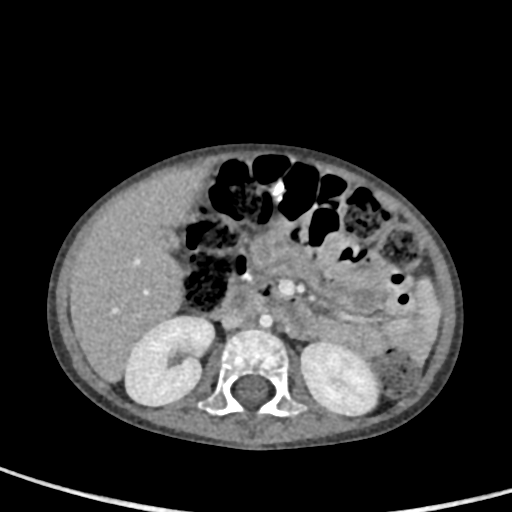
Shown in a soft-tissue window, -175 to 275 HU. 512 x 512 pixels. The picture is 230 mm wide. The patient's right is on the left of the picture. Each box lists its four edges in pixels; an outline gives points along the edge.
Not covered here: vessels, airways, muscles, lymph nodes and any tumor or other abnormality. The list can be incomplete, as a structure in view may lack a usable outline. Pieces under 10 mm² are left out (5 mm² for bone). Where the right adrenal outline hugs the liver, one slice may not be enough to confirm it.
Axial CT image, girl aged 3.
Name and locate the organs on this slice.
Spinal canal: left=235, top=375, right=268, bottom=406. The liver is at outline (199, 165) (210, 165) (211, 169) (193, 193) (182, 218) (173, 225) (157, 227) (151, 233) (152, 242) (177, 266) (179, 305) (175, 312) (137, 337) (127, 354) (121, 377) (115, 383) (108, 382) (89, 363) (72, 323) (70, 284) (77, 254) (99, 218) (125, 194) (166, 174). The gallbladder is at left=153, top=228, right=175, bottom=247. Duodenum: outline (265, 282) (275, 282) (276, 287) (283, 294) (298, 296) (303, 300) (317, 323) (317, 335) (313, 339) (301, 340) (295, 338) (279, 319) (269, 313) (261, 313) (251, 319) (244, 319) (236, 315) (222, 317) (226, 297) (235, 286) (241, 284) (257, 285). The small intestine is at outline (258, 152) (294, 154) (354, 180) (341, 200) (339, 223) (342, 233) (365, 245) (397, 270) (411, 275) (426, 275) (431, 279) (439, 300) (441, 319) (433, 346) (422, 365) (399, 344) (383, 345) (366, 361) (340, 345) (316, 339) (319, 325) (315, 309) (317, 306) (328, 308) (329, 305) (300, 279) (281, 277) (258, 283) (235, 282) (234, 257) (245, 236) (245, 228) (266, 227) (273, 222) (276, 213) (273, 194) (254, 178) (251, 171) (249, 157). Large intestine: outline (229, 156) (246, 158) (252, 178) (271, 194) (274, 214) (267, 225) (243, 227) (243, 236) (232, 259) (233, 281) (223, 298) (220, 317) (215, 319) (180, 309) (180, 232) (199, 188) (215, 166); outline (357, 183) (368, 186) (383, 197) (397, 210) (403, 223) (414, 226) (421, 234) (424, 243) (423, 257) (413, 271) (406, 272) (394, 267) (366, 244) (343, 232) (342, 204) (347, 192); left=370, top=345, right=420, bottom=399. The right kidney is at outline (182, 315) (205, 318) (215, 334) (198, 359) (202, 371) (198, 383) (187, 394) (163, 405) (148, 406) (135, 402) (126, 393) (124, 385) (124, 370) (134, 345) (156, 325). The left kidney is at outline (317, 342) (337, 346) (369, 367) (379, 388) (377, 404) (371, 411) (357, 416) (343, 415) (326, 409) (313, 398) (302, 374) (300, 358) (308, 346). The skeleton is at outline (249, 331) (261, 332) (275, 339) (283, 347) (287, 361) (287, 391) (305, 405) (302, 413) (263, 413) (261, 408) (274, 397) (276, 388) (266, 376) (249, 373) (236, 378) (229, 389) (241, 407) (239, 411) (217, 414) (197, 407) (197, 402) (211, 394) (218, 386) (222, 358) (228, 344) (237, 334). The outer skin contour is at outline (229, 144) (306, 149) (353, 164) (407, 198) (443, 240) (461, 287) (461, 342) (454, 366) (442, 388) (409, 420) (372, 437) (327, 446) (265, 451) (229, 449) (161, 435) (127, 423) (94, 403) (63, 370) (48, 332) (47, 296) (56, 256) (73, 225) (98, 198) (139, 170) (181, 152).